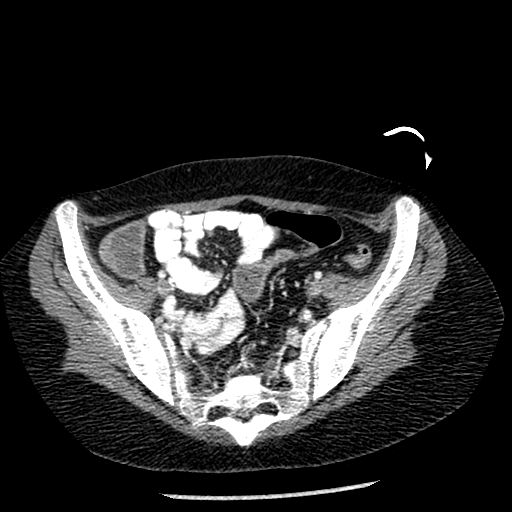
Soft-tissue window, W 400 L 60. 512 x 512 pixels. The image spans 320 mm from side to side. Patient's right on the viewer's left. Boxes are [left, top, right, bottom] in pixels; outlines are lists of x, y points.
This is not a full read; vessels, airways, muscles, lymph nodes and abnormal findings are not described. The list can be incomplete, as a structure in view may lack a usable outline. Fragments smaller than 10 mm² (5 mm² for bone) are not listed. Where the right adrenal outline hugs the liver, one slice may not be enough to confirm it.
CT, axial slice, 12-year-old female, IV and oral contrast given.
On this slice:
The small intestine is at outline 163,208 182,215 217,209 253,212 279,233 276,241 264,249 259,261 245,264 236,262 242,247 241,236 236,230 227,231 218,226 215,235 204,234 196,241 204,256 192,259 210,272 222,266 225,273 219,285 204,295 192,295 176,289 175,305 194,313 207,312 230,286 246,318 242,333 215,353 200,356 180,328 161,312 164,299 176,284 156,257 154,229 148,222 148,213; about 36.9 cm² on this slice. Large intestine: [97, 216, 147, 279]; outline 269,209 330,214 340,222 344,235 332,247 293,257 276,265 266,275 260,297 250,302 239,297 234,290 231,275 233,267 256,264 279,248 305,250 308,247 297,237 267,223 264,214; [342, 243, 372, 269]; about 26.2 cm² on this slice. Skeleton: outline 66,202 76,208 77,228 85,254 102,285 118,303 139,310 152,323 169,364 172,405 155,394 130,369 113,328 97,314 95,306 85,299 87,297 73,280 65,260 56,219 56,210; [164, 334, 175, 358]; [172, 360, 176, 365]; outline 176,369 179,371 180,370 184,375 185,389 190,395 188,401 194,402 192,405 195,407 190,405 184,405 181,408 180,407 179,403 182,398 179,396 176,390; outline 404,197 409,198 419,210 412,260 400,282 371,319 372,329 364,332 354,360 342,379 324,394 313,398 316,346 307,362 308,399 294,417 272,422 246,445 241,445 222,427 208,422 230,417 247,423 260,414 276,416 278,410 274,402 263,401 251,408 243,405 235,409 225,405 210,406 200,425 193,424 195,418 204,416 203,408 208,401 204,398 222,392 233,378 256,376 263,387 272,390 290,390 293,387 284,368 292,362 301,363 298,361 302,353 301,337 322,320 328,327 331,323 328,316 332,312 362,300 385,269 395,243 396,203. The outer skin contour is at outline 275,154 318,158 401,182 422,193 437,208 483,267 501,303 501,326 475,386 452,413 426,430 369,455 322,467 199,475 149,471 99,456 58,417 24,363 1,297 1,256 50,204 68,194 105,188 184,162.